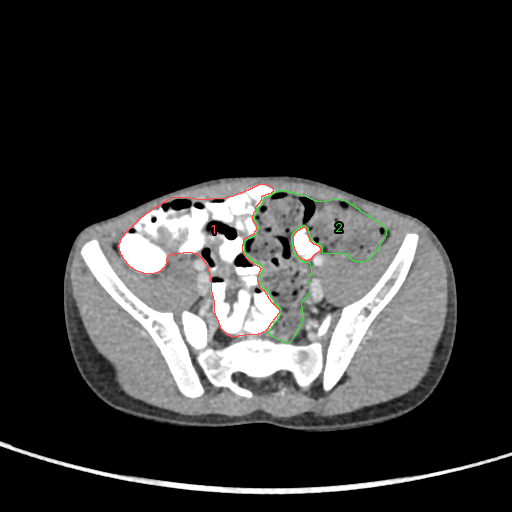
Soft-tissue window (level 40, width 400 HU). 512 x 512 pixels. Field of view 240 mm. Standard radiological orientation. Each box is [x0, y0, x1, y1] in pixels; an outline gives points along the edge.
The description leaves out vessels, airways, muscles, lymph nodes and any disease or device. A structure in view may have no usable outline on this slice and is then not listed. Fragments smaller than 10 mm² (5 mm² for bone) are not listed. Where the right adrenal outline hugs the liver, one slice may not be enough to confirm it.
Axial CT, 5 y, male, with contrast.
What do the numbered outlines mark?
1: small intestine
2: large intestine
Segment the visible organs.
| Organ or tissue | Where |
|---|---|
| Small intestine | outline 258,184 267,184 273,191 263,195 255,207 252,219 256,230 243,240 242,250 251,262 261,268 257,276 259,286 279,309 265,331 230,336 220,328 214,313 208,268 197,254 171,254 165,266 155,273 133,269 120,254 118,244 124,233 141,216 167,199 224,198; [293, 226, 320, 260]; 27.7 cm² |
| Large intestine | outline 278,190 303,194 317,201 345,200 386,229 375,253 361,262 352,260 345,253 322,253 322,247 310,238 304,225 292,234 293,251 301,260 310,263 311,273 309,293 301,303 302,322 289,342 268,333 281,310 260,284 263,268 244,252 244,241 258,228 254,220 256,209 264,197; 21.6 cm² |
| Bones | outline 409,234 417,237 417,243 405,278 368,326 337,381 326,388 321,372 302,385 289,369 279,369 264,376 234,371 230,375 231,381 249,392 248,396 214,384 199,361 203,351 187,341 185,345 202,392 196,397 184,394 149,332 108,293 82,255 84,246 95,241 123,284 148,307 171,314 182,335 184,313 200,318 207,332 204,350 219,352 247,340 292,346 318,344 325,360 343,310 361,299 379,281; [319, 319, 329, 334] |
| Skin surface | outline 243,176 293,177 326,184 407,214 424,224 438,239 453,271 456,328 441,378 414,409 381,423 332,431 301,432 267,424 193,428 158,423 120,412 104,402 87,384 72,355 64,316 65,269 78,236 95,223 151,200 210,180 |